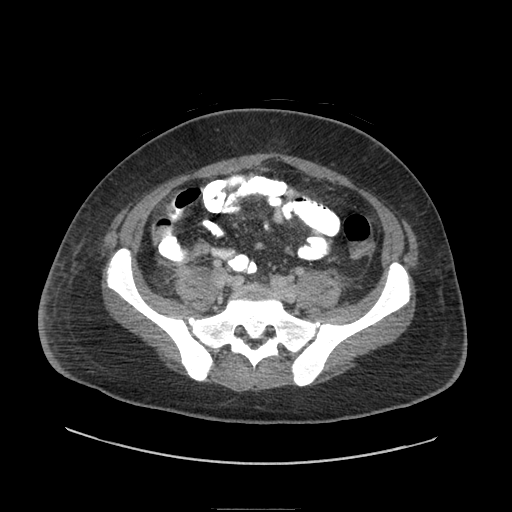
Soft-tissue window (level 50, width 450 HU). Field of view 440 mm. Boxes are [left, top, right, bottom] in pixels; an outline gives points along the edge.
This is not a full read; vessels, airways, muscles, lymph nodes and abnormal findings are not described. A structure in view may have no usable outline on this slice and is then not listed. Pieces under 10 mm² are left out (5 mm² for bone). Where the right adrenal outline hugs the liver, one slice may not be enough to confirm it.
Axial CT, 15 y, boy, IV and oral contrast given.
Structures:
Small intestine: outline 174,230 177,241 188,250 193,248 197,239 201,239 216,248 231,246 252,260 257,265 257,270 253,273 235,271 223,260 211,254 199,255 182,262 172,262 163,259 158,254 157,246 164,237 171,234; outline 246,173 286,182 331,209 340,219 331,252 322,259 299,258 296,250 306,239 306,227 295,218 275,224 269,205 260,200 242,202 235,214 211,213 199,201 176,222 168,214 163,214 172,195 186,186; 58.6 cm²
Large intestine: [151, 216, 173, 242]; [342, 212, 376, 258]; 12.1 cm²
Bones: outline 122,248 129,252 133,282 143,301 163,316 181,319 190,335 209,354 212,360 211,365 202,380 197,380 188,373 181,361 180,351 168,333 108,286 108,268 111,259; outline 394,262 407,274 408,300 375,323 342,340 330,352 319,373 305,385 294,381 292,366 315,340 318,326 311,338 296,351 279,342 277,354 262,358 254,366 246,356 234,352 229,343 212,347 202,342 188,321 191,317 200,320 217,315 231,300 273,299 280,302 287,313 301,320 321,325 350,324 364,316 376,303 with a hole 238,324 252,337 258,337 265,326 271,324 276,329 276,336 252,350 233,335
Skin surface: outline 257,107 307,112 355,126 388,148 426,191 449,244 467,331 465,362 455,381 443,391 406,407 330,423 230,423 121,401 65,377 48,361 38,332 40,297 64,235 91,191 118,163 160,132 208,112